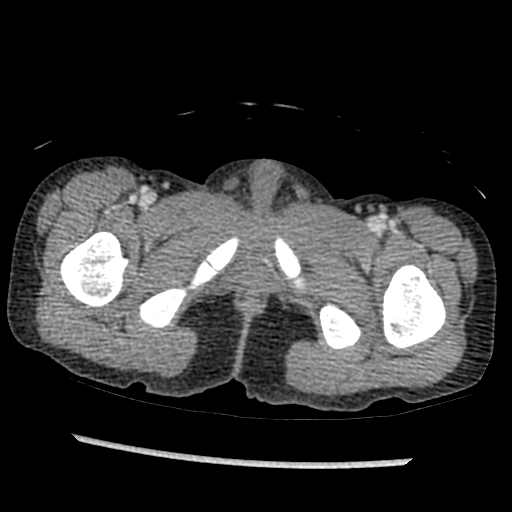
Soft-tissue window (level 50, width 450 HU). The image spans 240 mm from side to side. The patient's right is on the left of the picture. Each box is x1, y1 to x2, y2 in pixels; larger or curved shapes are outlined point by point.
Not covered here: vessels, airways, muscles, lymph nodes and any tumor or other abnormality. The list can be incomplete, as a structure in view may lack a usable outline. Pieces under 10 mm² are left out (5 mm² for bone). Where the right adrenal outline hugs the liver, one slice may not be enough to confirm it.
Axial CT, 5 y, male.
Anatomy:
The upper right femur is at outline [101, 232, 115, 236, 125, 267, 117, 294, 107, 303, 93, 305, 82, 301, 72, 293, 62, 277, 61, 267, 68, 254]; area 7.6 cm². The upper left femur is at outline [405, 266, 415, 267, 423, 273, 441, 299, 444, 315, 441, 323, 429, 335, 417, 343, 400, 347, 392, 343, 386, 335, 384, 302, 386, 290, 394, 274, 399, 268]; area 8.1 cm². The remaining bones are at x1=140 y1=288 x2=185 y2=327; outline [232, 238, 237, 239, 237, 245, 229, 261, 222, 268, 217, 270, 217, 272, 208, 280, 204, 281, 195, 287, 191, 287, 193, 284, 192, 281, 200, 265, 207, 260, 207, 257, 213, 250]; outline [278, 238, 280, 238, 288, 246, 297, 258, 297, 262, 299, 265, 299, 273, 295, 277, 288, 277, 278, 261, 278, 258, 275, 254, 275, 242]; x1=295 y1=279 x2=301 y2=286; x1=320 y1=305 x2=360 y2=348. The body surface (skin) is at outline [98, 156, 120, 157, 187, 178, 201, 178, 238, 160, 278, 160, 307, 172, 340, 196, 373, 194, 400, 199, 429, 198, 459, 208, 482, 229, 495, 266, 494, 336, 485, 367, 471, 385, 458, 392, 419, 402, 389, 400, 353, 412, 324, 412, 264, 403, 235, 385, 222, 385, 186, 397, 165, 397, 138, 388, 105, 385, 68, 371, 17, 338, 6, 310, 6, 293, 16, 231, 34, 190, 61, 166].